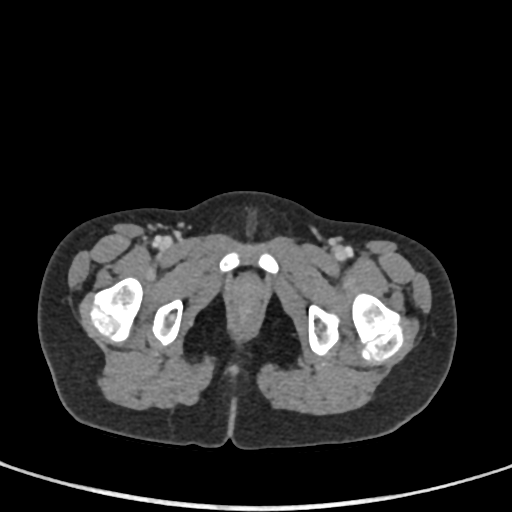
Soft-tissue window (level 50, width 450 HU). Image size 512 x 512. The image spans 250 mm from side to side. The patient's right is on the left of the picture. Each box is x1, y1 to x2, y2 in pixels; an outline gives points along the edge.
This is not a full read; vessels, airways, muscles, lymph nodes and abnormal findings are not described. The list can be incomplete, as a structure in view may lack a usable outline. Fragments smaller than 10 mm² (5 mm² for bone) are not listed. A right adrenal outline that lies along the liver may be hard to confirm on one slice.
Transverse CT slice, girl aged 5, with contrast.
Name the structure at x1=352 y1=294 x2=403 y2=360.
Left proximal femur.
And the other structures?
Right proximal femur: x1=90 y1=278 x2=142 y2=340
Other bones: x1=153 y1=300 x2=181 y2=344; x1=220 y1=253 x2=238 y2=270; x1=259 y1=254 x2=277 y2=272; x1=308 y1=306 x2=338 y2=354
Outer skin contour: outline [233, 191, 274, 194, 328, 218, 392, 230, 421, 244, 439, 261, 449, 279, 455, 302, 455, 348, 439, 389, 409, 421, 390, 433, 362, 441, 247, 451, 238, 448, 230, 438, 215, 448, 136, 438, 81, 423, 67, 411, 58, 396, 42, 351, 37, 319, 44, 272, 59, 243, 77, 226, 98, 216, 137, 208, 185, 208]